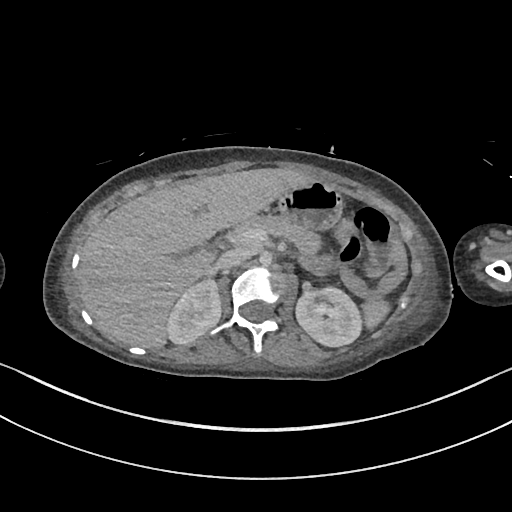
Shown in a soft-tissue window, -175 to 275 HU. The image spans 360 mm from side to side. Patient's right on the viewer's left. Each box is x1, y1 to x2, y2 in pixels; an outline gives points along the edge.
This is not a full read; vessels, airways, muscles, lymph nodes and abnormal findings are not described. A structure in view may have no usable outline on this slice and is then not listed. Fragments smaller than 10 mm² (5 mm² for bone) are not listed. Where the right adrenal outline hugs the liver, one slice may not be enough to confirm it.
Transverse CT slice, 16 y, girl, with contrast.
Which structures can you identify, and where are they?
Liver: outline [253, 169, 289, 170, 313, 179, 286, 189, 258, 210, 213, 233, 201, 243, 174, 247, 167, 252, 167, 257, 173, 261, 209, 254, 214, 256, 214, 261, 172, 304, 165, 318, 166, 340, 162, 345, 127, 345, 104, 332, 86, 307, 80, 283, 81, 251, 98, 224, 117, 209, 155, 192, 211, 176]; about 92.5 cm² on this slice
Right kidney: outline [207, 279, 212, 279, 217, 287, 221, 310, 219, 319, 207, 332, 192, 341, 183, 344, 172, 342, 167, 333, 167, 321, 170, 312, 188, 288]; about 12.4 cm² on this slice
Gallbladder: x1=169 y1=246 x2=203 y2=259; about 1.8 cm² on this slice
Pancreas: outline [260, 216, 282, 218, 307, 229, 313, 233, 319, 241, 318, 252, 315, 255, 306, 256, 289, 239, 272, 235, 264, 230, 257, 231, 254, 234, 260, 241, 273, 242, 275, 245, 273, 250, 253, 250, 244, 246, 233, 246, 228, 233, 240, 222]; about 10.7 cm² on this slice
Spinal canal: x1=242 y1=300 x2=271 y2=323
Stomach: x1=278 y1=182 x2=343 y2=231; about 11.8 cm² on this slice
Left kidney: outline [321, 287, 333, 287, 341, 290, 357, 308, 362, 322, 361, 329, 357, 338, 351, 343, 338, 347, 324, 345, 312, 338, 298, 322, 296, 306, 299, 297, 304, 292]; about 15.3 cm² on this slice
Small intestine: outline [361, 206, 383, 212, 399, 226, 407, 255, 407, 276, 383, 298, 361, 298, 355, 295, 338, 275, 314, 275, 306, 271, 299, 261, 300, 257, 311, 258, 338, 252, 352, 237, 354, 212] with a hole [360, 233, 363, 234, 369, 249, 368, 258, 362, 266, 367, 277, 380, 275, 391, 264, 395, 266, 374, 291, 349, 268, 361, 249]; about 24.6 cm² on this slice
Large intestine: x1=331 y1=218 x2=352 y2=244; x1=360 y1=300 x2=390 y2=331; about 5.5 cm² on this slice
Skeleton: x1=72 y1=254 x2=78 y2=267; x1=82 y1=311 x2=91 y2=323; x1=130 y1=347 x2=144 y2=354; outline [261, 267, 266, 269, 269, 273, 267, 279, 270, 290, 277, 296, 277, 298, 272, 302, 258, 298, 250, 299, 241, 304, 237, 309, 238, 314, 252, 324, 261, 324, 266, 320, 269, 320, 274, 321, 277, 325, 274, 330, 265, 331, 262, 334, 261, 349, 258, 352, 254, 348, 254, 337, 252, 332, 247, 327, 241, 326, 235, 321, 214, 333, 211, 332, 228, 323, 232, 318, 234, 313, 232, 287, 235, 281, 248, 270]; x1=485 y1=260 x2=510 y2=282
Outer skin contour: outline [214, 146, 259, 146, 330, 155, 365, 166, 400, 186, 436, 229, 448, 259, 452, 299, 440, 328, 413, 349, 359, 373, 329, 381, 168, 375, 111, 359, 62, 332, 48, 316, 42, 286, 50, 250, 70, 215, 94, 190, 122, 170, 163, 154]; outline [492, 222, 511, 225, 510, 305, 485, 305, 469, 298, 457, 283, 455, 270, 452, 269, 452, 253, 455, 252, 459, 240, 473, 228]